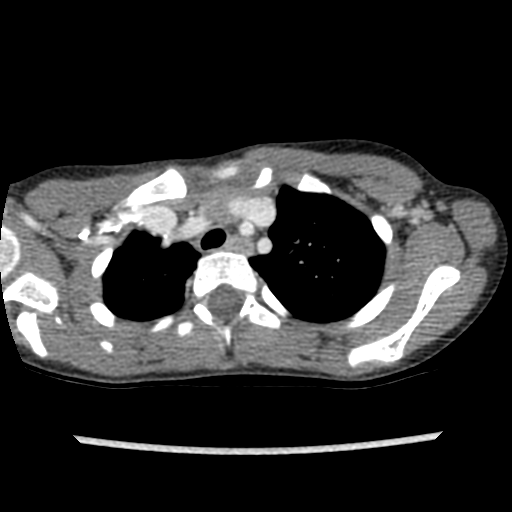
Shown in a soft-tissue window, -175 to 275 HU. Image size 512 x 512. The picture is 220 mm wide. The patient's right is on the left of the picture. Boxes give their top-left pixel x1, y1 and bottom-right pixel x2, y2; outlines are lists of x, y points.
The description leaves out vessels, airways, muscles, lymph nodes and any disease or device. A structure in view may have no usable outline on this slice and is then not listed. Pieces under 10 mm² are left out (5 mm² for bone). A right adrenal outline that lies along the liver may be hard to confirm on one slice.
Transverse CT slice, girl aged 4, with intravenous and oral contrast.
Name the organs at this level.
Right lung, vertebral canal, esophagus and left lung.
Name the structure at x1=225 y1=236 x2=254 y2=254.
Esophagus.
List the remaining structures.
Right lung: outline [135, 232, 156, 240, 161, 250, 186, 244, 196, 255, 194, 267, 183, 281, 179, 305, 168, 313, 150, 319, 119, 315, 108, 306, 105, 299, 104, 276, 110, 262, 115, 252]
Vertebral canal: x1=207 y1=284 x2=242 y2=319
Left lung: outline [286, 187, 305, 194, 330, 196, 348, 205, 365, 217, 383, 246, 383, 264, 374, 292, 354, 312, 344, 317, 318, 321, 298, 316, 279, 300, 251, 263, 253, 258, 267, 255, 273, 248, 270, 229, 278, 216, 280, 192]
Bone: x1=4 y1=272 x2=57 y2=312; outline [22, 312, 34, 313, 36, 315, 36, 322, 39, 330, 40, 339, 46, 351, 45, 355, 41, 356, 36, 353, 30, 343, 18, 329, 16, 320]; x1=51 y1=314 x2=61 y2=323; x1=90 y1=302 x2=113 y2=327; x1=91 y1=247 x2=112 y2=277; x1=101 y1=342 x2=111 y2=353; x1=130 y1=169 x2=186 y2=203; x1=153 y1=317 x2=171 y2=331; x1=178 y1=322 x2=191 y2=335; outline [216, 252, 227, 252, 245, 257, 256, 281, 255, 290, 250, 293, 259, 305, 276, 316, 279, 320, 278, 327, 254, 323, 250, 320, 248, 314, 240, 316, 240, 311, 249, 292, 234, 287, 229, 283, 222, 282, 199, 297, 195, 294, 193, 286, 199, 261]; x1=194 y1=303 x2=212 y2=324; x1=254 y1=167 x2=271 y2=187; x1=262 y1=286 x2=285 y2=315; x1=298 y1=174 x2=329 y2=192; outline [440, 266, 455, 268, 459, 272, 459, 279, 437, 297, 433, 305, 411, 332, 403, 347, 402, 355, 387, 362, 373, 359, 351, 365, 348, 356, 353, 349, 392, 334, 410, 319, 416, 310, 426, 280]; outline [390, 285, 393, 286, 393, 290, 387, 303, 382, 310, 368, 322, 359, 326, 350, 327, 349, 324, 353, 321, 355, 316, 382, 290]; x1=372 y1=216 x2=392 y2=243
Body surface (skin): outline [326, 139, 368, 140, 396, 148, 442, 180, 482, 195, 503, 222, 510, 236, 510, 261, 480, 314, 437, 354, 405, 371, 358, 382, 233, 376, 123, 384, 85, 383, 40, 370, 24, 358, 1, 306, 0, 281, 1, 206, 20, 181, 43, 170, 65, 165, 198, 157, 255, 144]